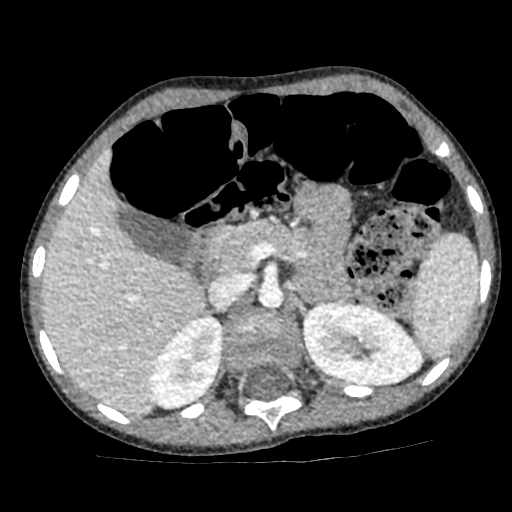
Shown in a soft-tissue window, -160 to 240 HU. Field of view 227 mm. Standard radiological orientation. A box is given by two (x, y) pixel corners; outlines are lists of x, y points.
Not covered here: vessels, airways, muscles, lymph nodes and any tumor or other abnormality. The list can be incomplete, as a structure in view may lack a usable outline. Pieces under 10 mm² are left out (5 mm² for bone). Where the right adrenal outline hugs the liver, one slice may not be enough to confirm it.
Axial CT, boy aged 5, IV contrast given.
Anatomy:
Liver at outline (108, 149) (106, 176) (115, 199) (114, 219) (119, 233) (146, 256) (187, 272) (204, 294) (201, 311) (171, 335) (153, 360) (148, 379) (153, 406) (146, 414) (116, 409) (84, 391) (56, 355) (42, 312) (43, 279) (54, 230) (84, 178). Large intestine: outline (340, 89) (375, 92) (392, 102) (414, 125) (430, 159) (447, 169) (454, 178) (454, 186) (445, 198) (443, 229) (425, 250) (415, 272) (407, 325) (360, 302) (344, 263) (354, 232) (389, 199) (390, 191) (385, 183) (355, 187) (341, 181) (316, 182) (290, 169) (286, 178) (292, 199) (289, 208) (280, 211) (252, 208) (240, 218) (198, 227) (187, 227) (133, 207) (120, 199) (112, 187) (108, 174) (112, 145) (126, 130) (153, 118) (160, 111) (210, 104) (257, 91) (321, 94). The gallbladder is at outline (117, 203) (188, 231) (191, 236) (191, 245) (185, 263) (180, 266) (166, 263) (146, 254) (132, 244) (123, 235) (116, 220). Right kidney: outline (210, 316) (220, 323) (223, 338) (215, 377) (205, 392) (193, 401) (176, 408) (160, 407) (151, 394) (152, 373) (160, 352) (185, 325) (195, 319). Duodenum at outline (219, 224) (222, 226) (212, 236) (208, 252) (209, 261) (217, 274) (208, 287) (204, 290) (200, 282) (185, 268) (191, 254) (193, 241) (192, 234) (196, 230) (201, 228). Right adrenal gland: (204, 308)-(216, 314). Pancreas at outline (260, 224) (274, 224) (293, 233) (305, 247) (307, 262) (304, 264) (299, 263) (278, 246) (264, 240) (255, 243) (251, 247) (249, 251) (251, 260) (244, 269) (221, 272) (214, 267) (210, 258) (211, 245) (220, 230) (233, 226). The spinal canal is at (244, 363)-(289, 401). The small intestine is at outline (306, 181) (337, 184) (351, 193) (353, 223) (341, 261) (352, 291) (350, 301) (308, 303) (296, 293) (292, 283) (294, 269) (310, 262) (308, 248) (294, 229) (303, 220) (294, 209) (294, 190). The left kidney is at outline (324, 303) (366, 306) (390, 318) (419, 345) (422, 361) (418, 369) (401, 381) (385, 385) (353, 383) (323, 371) (308, 352) (302, 324) (307, 311). The spleen is at outline (445, 232) (466, 236) (475, 246) (479, 262) (478, 309) (462, 339) (443, 357) (434, 358) (416, 339) (412, 310) (421, 262) (433, 243). The skeleton is at (32, 246)-(45, 276); (40, 330)-(61, 372); (59, 175)-(78, 204); (98, 404)-(128, 423); (181, 403)-(203, 418); outline (281, 397) (295, 398) (299, 401) (300, 406) (294, 410) (283, 414) (277, 421) (274, 429) (272, 429) (258, 415) (251, 415) (245, 412) (245, 407) (254, 400) (271, 402); (344, 385)-(371, 396); (422, 358)-(449, 384); (436, 142)-(448, 156); (467, 186)-(482, 212); (480, 260)-(490, 301). Outer skin contour at outline (326, 66) (365, 69) (405, 89) (454, 136) (487, 189) (499, 234) (500, 281) (491, 320) (472, 359) (442, 394) (401, 420) (356, 433) (305, 437) (256, 452) (209, 457) (174, 456) (133, 447) (94, 429) (76, 416) (50, 386) (31, 350) (22, 319) (22, 259) (34, 220) (55, 179) (109, 115) (133, 95) (153, 84) (185, 76) (257, 78).